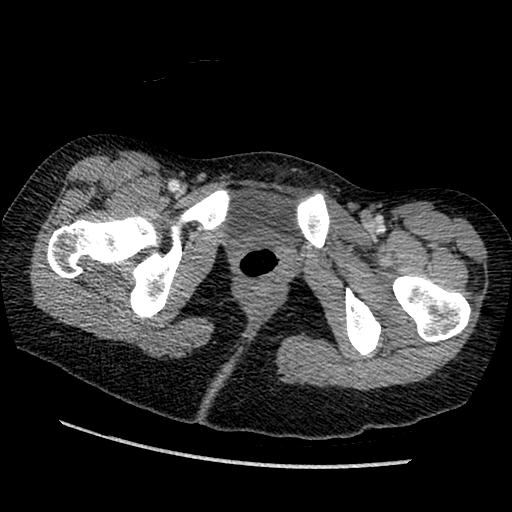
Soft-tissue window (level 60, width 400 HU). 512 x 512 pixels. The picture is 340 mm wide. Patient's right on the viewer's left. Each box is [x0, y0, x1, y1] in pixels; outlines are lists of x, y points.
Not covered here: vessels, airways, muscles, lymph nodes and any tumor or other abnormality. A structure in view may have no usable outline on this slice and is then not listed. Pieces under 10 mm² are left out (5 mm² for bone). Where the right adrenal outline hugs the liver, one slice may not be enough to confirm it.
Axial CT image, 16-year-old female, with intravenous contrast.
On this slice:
[{"structure": "right proximal femur", "location": ["outline 131,216 139,216 151,225 156,238 154,245 146,244 120,260 99,260 88,253 81,254 74,263 81,271 73,277 59,275 50,265 47,256 48,244 52,234 59,228 78,220 112,223 123,221"]},
{"structure": "urinary bladder", "location": ["outline 241,188 263,190 291,199 295,203 294,218 300,239 290,239 266,226 253,227 240,233 230,234 226,229 226,221 234,193"]},
{"structure": "uterus and cervix", "location": ["outline 257,229 270,230 287,240 294,247 297,254 295,268 287,279 244,277 236,274 229,266 227,252 231,240 240,234"]},
{"structure": "rectum", "location": ["[240, 279, 284, 313]"]},
{"structure": "left proximal femur", "location": ["outline 402,276 418,278 445,292 462,296 469,307 463,328 442,340 423,339 418,332 417,322 394,294 393,283"]},
{"structure": "other bones", "location": ["outline 173,226 178,227 182,254 170,284 166,302 152,316 141,317 133,310 130,302 130,295 135,287 133,271 140,263 154,253 163,257 170,251 174,241 172,235", "outline 218,190 223,190 228,196 226,214 224,219 218,225 212,229 205,229 202,224 196,219 181,221 182,215 187,210", "[297, 193, 329, 247]", "[345, 288, 380, 355]"]},
{"structure": "outer skin contour", "location": ["outline 94,134 115,134 142,140 189,158 279,152 319,164 369,190 444,188 462,192 481,202 510,232 510,296 489,359 470,394 456,408 407,427 380,429 347,439 304,441 216,431 173,421 124,403 24,351 14,338 1,296 1,219 33,172 53,152 77,138"]}]